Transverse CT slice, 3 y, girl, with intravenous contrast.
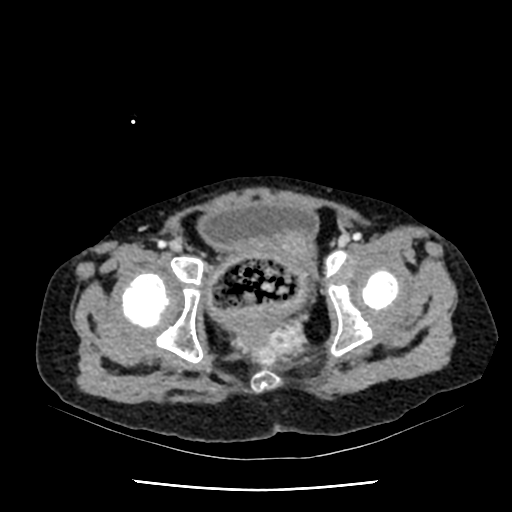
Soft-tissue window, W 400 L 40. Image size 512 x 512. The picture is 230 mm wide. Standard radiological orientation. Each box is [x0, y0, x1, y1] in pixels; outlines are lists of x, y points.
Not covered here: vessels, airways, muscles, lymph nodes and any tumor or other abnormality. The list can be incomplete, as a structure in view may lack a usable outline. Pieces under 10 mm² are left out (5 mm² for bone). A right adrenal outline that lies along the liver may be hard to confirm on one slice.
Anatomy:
Right femoral head: outline 145,273 155,274 162,280 170,297 170,306 166,315 159,322 149,327 141,328 130,323 125,317 122,308 122,297 127,282
Urinary bladder: outline 258,202 293,204 308,208 317,216 317,230 312,236 288,233 273,243 244,249 218,249 199,234 196,224 204,214 226,206
Rectum: outline 256,253 283,258 302,272 307,281 304,304 295,313 264,325 228,327 219,324 209,315 205,305 205,290 210,276 224,261
Uterus and cervix: outline 289,235 304,236 310,241 313,249 313,260 309,269 304,270 289,259 269,251 269,247 271,245 277,243
Left femoral head: outline 379,270 387,270 392,273 398,283 397,296 387,307 381,310 373,309 367,306 361,296 362,289 367,283 369,276
Other bones: outline 186,288 197,290 199,293 194,324 195,335 201,348 202,357 195,363 172,351 160,347 156,343 156,339 169,327 173,326 182,315 185,304 183,291; outline 181,257 184,257 187,260 197,264 197,268 201,272 200,282 198,284 182,281 172,269 172,260 174,258; [252, 374, 276, 391]; [326, 251, 346, 276]; outline 332,285 346,286 348,289 350,303 367,322 372,333 370,339 367,339 337,356 331,351 338,332 338,316 328,291
Skin surface: outline 246,176 296,178 375,198 405,211 449,241 473,272 495,327 493,346 480,373 465,385 437,395 383,425 336,436 287,433 238,443 191,442 129,429 80,411 59,398 43,379 36,361 42,303 56,271 127,216 200,186